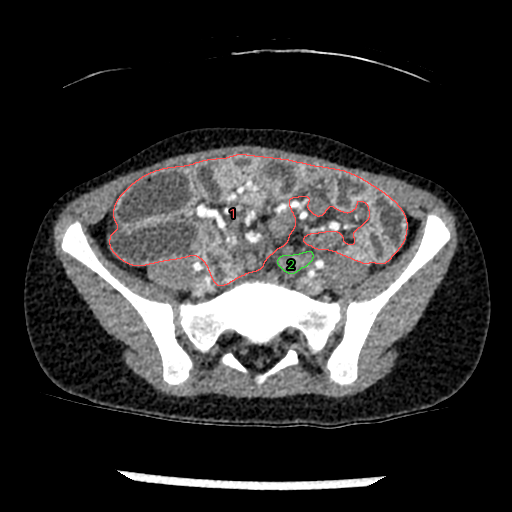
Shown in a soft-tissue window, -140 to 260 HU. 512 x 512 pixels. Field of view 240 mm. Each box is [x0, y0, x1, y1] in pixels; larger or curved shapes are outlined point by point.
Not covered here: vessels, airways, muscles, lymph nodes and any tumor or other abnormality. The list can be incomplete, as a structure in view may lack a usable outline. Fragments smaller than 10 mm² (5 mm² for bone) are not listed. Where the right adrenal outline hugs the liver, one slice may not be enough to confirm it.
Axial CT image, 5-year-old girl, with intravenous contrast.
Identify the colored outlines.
1: small intestine
2: large intestine
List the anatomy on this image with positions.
[{"structure": "small intestine", "location": ["outline 236,154 288,159 344,170 362,178 388,195 403,211 407,222 403,243 385,263 362,263 335,251 314,248 303,241 304,236 325,231 337,231 346,243 352,244 353,232 369,216 368,207 358,201 350,212 330,206 317,216 307,207 309,199 299,196 289,200 295,226 287,242 271,254 260,269 224,285 213,281 205,263 195,255 132,265 112,251 109,239 117,228 113,217 114,205 132,183 162,168"], "area": "54.0 cm²"},
{"structure": "large intestine", "location": ["[277, 251, 313, 273]"], "area": "1.2 cm²"},
{"structure": "bones", "location": ["outline 76,222 79,223 98,261 113,277 140,297 170,305 173,312 175,339 191,361 188,376 184,381 169,384 164,379 158,347 149,328 132,304 98,273 62,249 63,235", "outline 247,282 297,292 319,302 336,303 340,307 340,318 324,345 316,351 306,335 291,325 262,342 252,341 228,328 208,349 203,351 196,347 180,323 180,306 207,302", "[222, 353, 245, 371]", "outline 291,349 296,353 297,362 287,365 276,372 268,375 262,382 259,383 258,377 264,375 274,367 286,356 288,351", "outline 429,215 437,216 444,223 450,234 449,239 399,287 377,313 358,355 356,378 348,384 334,381 330,377 327,363 343,339 347,307 351,302 358,303 374,298 401,275 418,250"]},
{"structure": "skin surface", "location": ["outline 207,127 286,129 324,136 422,176 455,198 479,240 490,301 483,350 472,373 456,392 420,413 375,423 331,428 228,426 171,421 106,409 62,390 48,377 30,343 24,311 28,260 46,214 65,193 145,148 175,134"]}]